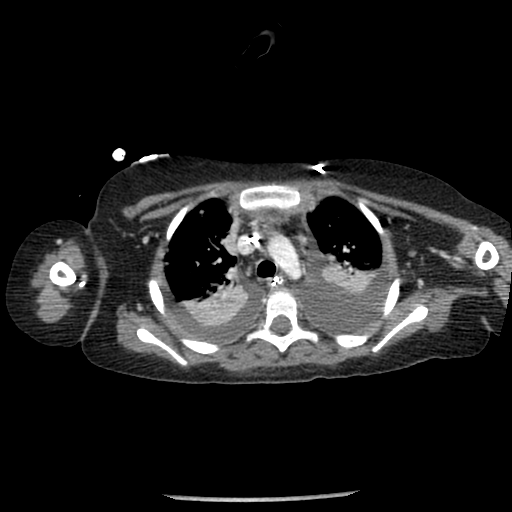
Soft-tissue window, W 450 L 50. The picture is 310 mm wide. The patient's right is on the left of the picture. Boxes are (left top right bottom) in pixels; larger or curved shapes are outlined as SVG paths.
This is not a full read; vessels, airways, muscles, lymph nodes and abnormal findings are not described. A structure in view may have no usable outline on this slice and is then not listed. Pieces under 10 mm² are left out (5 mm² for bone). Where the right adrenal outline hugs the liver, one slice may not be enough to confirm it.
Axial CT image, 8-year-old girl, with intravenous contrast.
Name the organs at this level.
Spinal canal, right lung, left lung and esophagus.
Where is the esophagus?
At (268 274 284 287).
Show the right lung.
Outline M211 199L219 200L223 204L231 220L228 229L219 239V244L233 257L234 262L223 274L224 279L212 283L202 295L179 299L172 291L166 276L169 245L185 217L200 204Z; 17.2 cm².
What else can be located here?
Spinal canal: (270 315 291 333)
Left lung: outline M329 197H337L351 204L372 226L381 248L377 263L362 269L347 259L331 252H325L320 248L308 223V215Z; 12.7 cm²
Bones: (49 261 75 286); outline M140 328L147 330L157 339L173 350L186 362L182 364L168 351L160 346L154 343L142 341L137 335V331Z; outline M152 280H154L157 283L161 293L163 313L156 307L151 298L149 283Z; outline M186 207L187 209L183 217L170 237L168 238L167 231L169 225L177 214L183 208Z; (183 339 217 353); (240 185 300 208); outline M279 291L287 292L294 299L296 304L297 325L303 331L315 334L317 337L315 341L310 338H299L290 343L283 351H281L271 342L259 337L248 339L249 335L264 328L267 315V301L272 294Z with a hole M278 314H284L287 316L292 325L291 331L285 336L281 337L272 334L268 330L273 318Z; (337 335 366 347); outline M360 202L377 219L382 230L381 233L376 229L362 211L360 207Z; outline M417 305H422L427 309V314L425 317L419 321L411 322L405 325L388 339L383 345L374 351L373 348L399 323L404 320L417 307Z; outline M395 280L398 281V295L392 309L385 315V301L389 289Z; (475 241 498 269)
Skin surface: outline M155 154L196 155L235 161H322L357 157L401 164L430 174L510 224V299L501 323L487 343L472 355L432 359L384 373L295 383H178L146 379L101 367L75 347L50 345L29 336L14 322L4 299L8 274L20 245L30 233L48 222L87 219L102 188L121 168Z